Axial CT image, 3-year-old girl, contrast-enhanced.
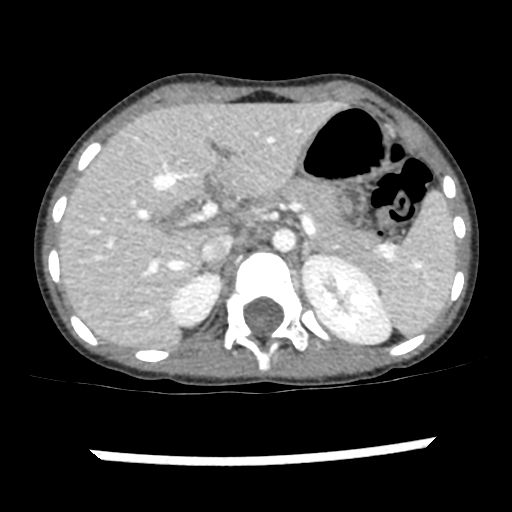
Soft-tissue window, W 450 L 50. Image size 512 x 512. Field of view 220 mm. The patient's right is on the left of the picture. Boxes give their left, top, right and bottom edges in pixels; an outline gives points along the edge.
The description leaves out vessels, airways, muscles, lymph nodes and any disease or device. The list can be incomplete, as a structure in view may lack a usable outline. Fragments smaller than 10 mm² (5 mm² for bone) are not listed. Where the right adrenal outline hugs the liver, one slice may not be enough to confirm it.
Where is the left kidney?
Outline (318, 254) (343, 259) (370, 279) (390, 324) (386, 338) (369, 344) (352, 342) (330, 330) (321, 321) (306, 295) (302, 279) (305, 261).
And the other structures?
- Liver: outline (302, 102) (345, 102) (347, 105) (329, 114) (313, 131) (301, 148) (292, 175) (278, 189) (259, 197) (228, 198) (207, 176) (197, 194) (165, 217) (169, 226) (180, 230) (227, 228) (206, 240) (199, 251) (199, 270) (171, 297) (170, 315) (180, 331) (179, 340) (168, 347) (129, 346) (111, 341) (88, 326) (68, 296) (60, 244) (66, 210) (74, 189) (105, 145) (138, 118) (169, 107); left=234, top=208, right=251, bottom=218
- Right kidney: outline (204, 273) (214, 273) (218, 275) (220, 281) (219, 293) (210, 310) (198, 323) (190, 326) (181, 325) (172, 315) (171, 306) (173, 298) (184, 285)
- Right adrenal: left=202, top=263, right=220, bottom=272
- Vertebral canal: outline (261, 298) (266, 298) (273, 301) (278, 306) (281, 312) (281, 320) (277, 327) (270, 333) (266, 334) (258, 334) (253, 332) (248, 327) (245, 320) (246, 307) (254, 300)
- Pancreas: outline (294, 178) (303, 178) (333, 187) (341, 224) (346, 228) (365, 232) (375, 240) (373, 250) (388, 263) (379, 288) (362, 269) (338, 255) (321, 249) (313, 242) (315, 227) (311, 215) (299, 203) (286, 199) (282, 193) (284, 183)
- Stomach: outline (356, 106) (371, 113) (383, 128) (387, 156) (382, 168) (364, 179) (342, 183) (326, 183) (304, 175) (299, 161) (316, 130) (338, 110)
- Left adrenal: left=301, top=241, right=318, bottom=261
- Small bowel: outline (350, 184) (357, 185) (362, 188) (365, 194) (363, 215) (359, 224) (355, 227) (349, 227) (341, 221) (337, 195) (338, 188) (340, 186)
- Large bowel: outline (391, 140) (401, 143) (424, 161) (432, 170) (434, 179) (413, 218) (405, 224) (390, 228) (383, 239) (379, 239) (373, 234) (378, 229) (378, 221) (369, 203) (369, 196) (372, 185) (386, 168)
- Spleen: outline (432, 190) (443, 196) (449, 210) (454, 268) (449, 292) (440, 310) (422, 330) (410, 336) (402, 333) (389, 317) (382, 304) (381, 289) (390, 265)
- Bone: left=48, top=250, right=60, bottom=281; left=52, top=196, right=66, bottom=222; left=71, top=316, right=97, bottom=345; left=78, top=143, right=100, bottom=170; left=136, top=351, right=167, bottom=362; outline (253, 254) (274, 254) (294, 272) (289, 276) (293, 283) (296, 282) (293, 287) (302, 307) (300, 315) (311, 310) (328, 336) (328, 339) (323, 339) (315, 334) (300, 316) (299, 323) (307, 334) (304, 349) (297, 348) (288, 337) (273, 337) (272, 334) (283, 321) (283, 308) (271, 297) (261, 295) (254, 298) (242, 308) (244, 321) (250, 330) (246, 338) (265, 354) (270, 352) (274, 343) (277, 344) (268, 357) (266, 369) (260, 368) (257, 356) (245, 345) (234, 340) (228, 349) (224, 344) (229, 326) (227, 301) (235, 293) (236, 276) (241, 263); left=390, top=334, right=424, bottom=355; left=443, top=176, right=455, bottom=198; left=451, top=272, right=464, bottom=300; left=453, top=216, right=465, bottom=238
- Body surface (skin): outline (183, 73) (260, 80) (319, 74) (350, 75) (389, 92) (434, 131) (467, 183) (479, 240) (477, 274) (469, 304) (455, 330) (441, 346) (409, 367) (339, 387) (304, 388) (274, 384) (190, 386) (139, 379) (108, 369) (84, 356) (65, 338) (49, 313) (35, 269) (36, 221) (49, 182) (74, 143) (110, 108) (155, 80)